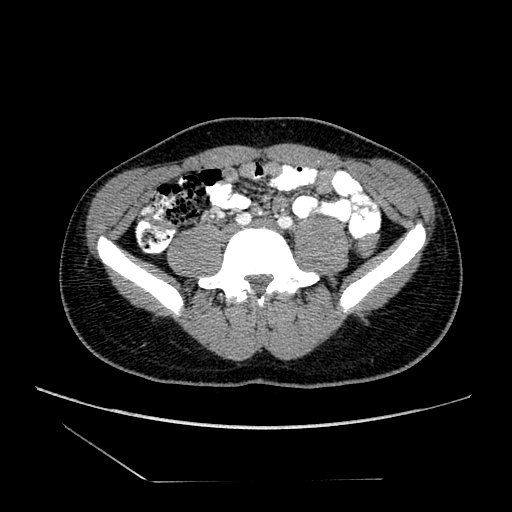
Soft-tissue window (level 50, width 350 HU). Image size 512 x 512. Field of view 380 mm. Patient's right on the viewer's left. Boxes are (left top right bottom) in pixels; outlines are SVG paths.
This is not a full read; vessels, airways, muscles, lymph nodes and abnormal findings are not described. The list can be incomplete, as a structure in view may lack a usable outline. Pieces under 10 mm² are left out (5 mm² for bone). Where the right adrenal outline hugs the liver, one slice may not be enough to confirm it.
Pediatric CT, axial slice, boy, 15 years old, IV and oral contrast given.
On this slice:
Small intestine: outline M268 160L304 168L345 170L379 208V229L351 240L345 226L333 216H295L291 211L293 199L305 196L304 193L278 191L250 180L235 185L239 193L250 198L251 204L247 208L218 207L209 201L206 188L196 173L206 168Z
Large intestine: outline M188 171L194 174L204 189L206 204L203 212L197 220L180 228L160 255L150 256L140 249L136 241L135 225L138 213L158 185Z; (355 233 380 258)
Bones: outline M101 237L111 242L130 261L173 287L182 299V304L178 312L175 313L167 308L151 293L107 265L100 257L97 248L98 241Z; outline M253 229L266 230L279 237L289 248L298 268L304 272H313L318 279L310 285L298 287L293 293L277 290L269 292L266 288L273 279L271 274H248L244 279L250 288L244 291L246 297L239 302L235 296L227 297L220 287L208 289L201 287L198 282L200 278L214 276L221 269L224 253L231 240L239 233Z; (258 297 264 304); outline M417 225H420L424 229L425 238L422 246L413 257L376 284L356 304L345 308L341 304L344 290L390 256L409 232Z
Skin surface: outline M275 116L313 118L355 132L404 156L435 183L455 227L462 274L457 309L441 340L418 363L397 375L324 389L260 384L238 387L172 385L127 375L100 360L73 330L60 293V257L64 237L83 194L110 169L190 126L220 118Z